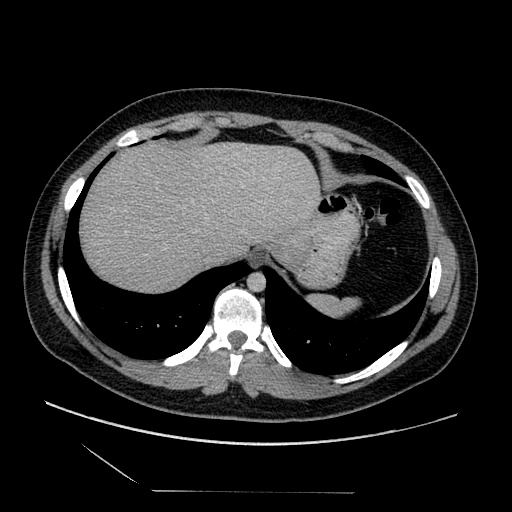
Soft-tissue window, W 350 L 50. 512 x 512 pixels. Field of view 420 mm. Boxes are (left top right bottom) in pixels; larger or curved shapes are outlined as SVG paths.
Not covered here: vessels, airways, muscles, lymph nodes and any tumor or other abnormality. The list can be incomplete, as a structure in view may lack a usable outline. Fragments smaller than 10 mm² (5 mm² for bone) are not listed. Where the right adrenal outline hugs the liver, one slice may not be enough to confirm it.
Pediatric CT, axial slice, male aged 15, with intravenous and oral contrast.
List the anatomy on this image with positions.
Right lung: outline M86 187L77 218L79 250L91 273L114 288L158 296L178 290L213 268L237 262L247 265L248 271L244 275L215 294L201 332L180 351L154 359L127 355L104 342L82 318L64 268V241L70 213Z. Liver: outline M151 141L192 149L223 142L275 145L302 152L313 170L317 194L309 242L299 267H288L260 247L248 245L235 257L203 269L164 292L129 289L98 276L86 260L80 239V219L88 193L100 170L113 156Z. Spinal canal at (227 330 247 346). The esophagus is at (249 252 264 267). Left lung: outline M266 268L271 269L318 314L338 322L385 318L407 306L424 287L427 294L411 330L376 359L342 373H315L299 367L274 337L266 316Z; outline M364 157L372 158L390 168L398 178V180H394L389 177H384L382 175H377L373 173L364 164Z. The stomach is at outline M332 192L344 196L355 209L359 233L339 281L328 287H311L298 281V271L310 249L316 205L324 194Z. The spleen is at (305 294 362 318). Large intestine at (362 194 403 227). The bones are at outline M60 269L65 275L77 319L69 310L62 296L58 280V272Z; outline M80 178L83 180L81 190L73 204L67 209L64 204L66 194L70 186Z; outline M132 130L135 132L137 140L126 145H119L118 143L120 139Z; outline M234 289L247 292L259 304L261 323L255 340L263 348L260 351L250 348L242 349L248 336L243 331L234 329L227 335L229 348L222 346L212 350L209 344L217 336L213 330L193 357L172 366L166 365L165 361L168 358L189 347L200 336L206 326H210L212 330L214 329L216 302L223 293Z; (229 354 242 374); outline M265 327L269 329L276 344L289 361L290 364L288 366L282 365L276 359L267 343L262 338V333Z; outline M404 342L406 343V345L403 350L386 366L376 372L357 379L343 382L337 381L358 374L369 367L386 353Z; outline M405 176L412 178L423 188L428 197V207H424L421 204L410 187Z; (430 258 441 296). Skin surface: outline M184 88H245L336 100L391 120L421 144L439 167L461 209L477 258V293L471 319L457 351L439 373L393 399L358 413L312 423L265 425L179 417L142 407L97 385L42 345L26 310L22 274L30 221L44 187L64 159L115 112L147 96Z.